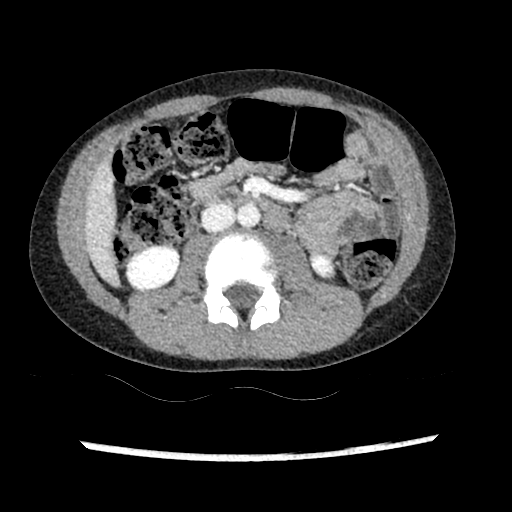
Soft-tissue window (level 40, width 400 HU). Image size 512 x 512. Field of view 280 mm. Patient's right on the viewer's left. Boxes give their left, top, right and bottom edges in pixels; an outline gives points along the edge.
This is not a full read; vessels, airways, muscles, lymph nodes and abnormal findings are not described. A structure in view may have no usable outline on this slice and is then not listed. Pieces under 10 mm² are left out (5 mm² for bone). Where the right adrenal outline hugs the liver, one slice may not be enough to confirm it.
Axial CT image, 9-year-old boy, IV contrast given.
Structures:
Liver: outline (109, 148) (111, 148) (109, 168) (116, 206) (116, 217) (109, 237) (109, 249) (120, 287) (110, 285) (98, 273) (88, 254) (85, 237) (85, 199) (88, 183). Large intestine at outline (239, 97) (343, 112) (348, 122) (343, 137) (345, 157) (317, 172) (299, 171) (287, 159) (249, 161) (233, 151) (224, 160) (196, 166) (174, 161) (169, 168) (183, 184) (197, 212) (196, 232) (175, 246) (165, 243) (144, 245) (133, 251) (123, 268) (118, 269) (110, 239) (132, 189) (130, 184) (115, 182) (112, 176) (111, 160) (118, 141) (131, 128) (145, 123) (160, 123) (174, 132) (189, 116) (205, 109) (215, 112) (225, 124) (227, 104); outline (369, 237) (395, 238) (398, 241) (399, 249) (385, 277) (370, 289) (358, 290) (352, 288) (344, 276) (341, 252) (348, 243). Right kidney at outline (152, 245) (169, 246) (176, 250) (179, 257) (177, 271) (167, 283) (160, 287) (150, 290) (135, 289) (126, 276) (126, 265) (136, 252). The small intestine is at outline (237, 157) (247, 162) (282, 164) (285, 166) (286, 172) (281, 176) (250, 173) (244, 175) (236, 182) (229, 183) (213, 191) (207, 198) (207, 203) (205, 205) (195, 202) (186, 187) (186, 182) (214, 174); outline (352, 129) (363, 130) (368, 135) (393, 171) (401, 206) (399, 236) (372, 235) (352, 239) (333, 259) (320, 251) (308, 251) (293, 231) (276, 233) (265, 229) (261, 219) (263, 212) (273, 212) (279, 205) (300, 207) (321, 193) (348, 188) (376, 203) (380, 201) (367, 177) (323, 189) (312, 182) (315, 174) (347, 156) (344, 138). The duodenum is at outline (229, 186) (236, 186) (243, 191) (255, 196) (269, 198) (276, 204) (277, 207) (272, 211) (264, 211) (252, 202) (244, 203) (236, 208) (226, 203) (211, 203) (209, 201) (211, 195) (216, 191). Left kidney at outline (312, 252) (322, 253) (330, 258) (333, 264) (333, 275) (331, 277) (323, 277) (313, 269) (309, 257). Bones at outline (230, 235) (252, 238) (263, 246) (268, 255) (264, 268) (272, 275) (272, 285) (279, 297) (278, 317) (254, 329) (250, 324) (251, 319) (263, 290) (243, 279) (236, 280) (222, 290) (229, 308) (237, 318) (236, 325) (214, 323) (208, 318) (204, 300) (208, 287) (206, 265) (214, 247). The skin surface is at outline (242, 69) (289, 70) (333, 80) (384, 102) (413, 126) (437, 160) (453, 212) (453, 258) (440, 294) (412, 327) (391, 342) (352, 359) (312, 369) (175, 371) (132, 361) (90, 343) (53, 313) (32, 274) (30, 230) (46, 179) (63, 153) (81, 134) (128, 102) (182, 80).